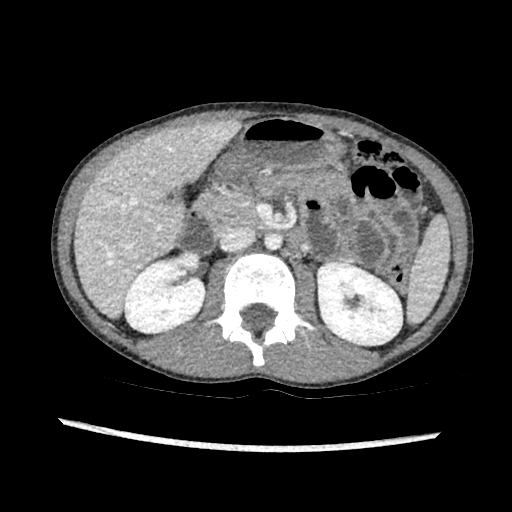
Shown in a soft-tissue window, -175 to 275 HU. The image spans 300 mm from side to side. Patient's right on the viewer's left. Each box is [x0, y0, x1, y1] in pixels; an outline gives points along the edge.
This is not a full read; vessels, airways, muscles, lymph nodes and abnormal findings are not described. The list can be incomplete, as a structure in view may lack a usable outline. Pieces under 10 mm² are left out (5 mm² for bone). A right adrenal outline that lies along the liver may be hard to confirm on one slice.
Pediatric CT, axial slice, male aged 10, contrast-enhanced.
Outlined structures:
Liver: outline 228,120 241,124 204,170 192,181 168,187 162,193 162,199 168,206 181,202 184,207 175,245 138,271 127,287 119,316 107,316 86,293 75,254 78,213 90,186 111,160 144,138 175,128
Gallbladder: [164, 189, 177, 204]
Spleen: outline 437,214 444,216 448,227 447,272 439,294 428,314 420,322 411,324 407,320 409,272 425,232
Stomach: outline 274,117 302,120 332,132 343,141 344,154 331,163 306,168 280,168 252,162 232,179 217,179 213,174 214,164 236,142 245,127 256,120
Pancreas: outline 202,193 219,193 230,197 250,198 255,206 263,227 254,229 247,226 231,226 223,216 211,214 204,207 195,202 196,198
Duodenum: [177, 206, 227, 254]; outline 294,225 299,226 303,234 303,241 297,249 290,247 281,235 271,233 268,231 284,230
Small intestine: outline 365,164 406,166 417,175 421,184 421,210 416,219 417,249 414,253 403,251 385,270 314,256 305,242 298,196 290,190 262,195 247,175 249,171 265,175 293,170 344,171
Large intestine: [349, 138, 406, 165]; [388, 252, 412, 295]
Right kidney: outline 183,253 196,255 198,267 194,272 182,267 180,276 172,283 182,284 193,277 202,281 205,294 198,311 187,321 165,331 147,333 133,328 125,316 125,301 131,284 151,264 175,258
Left kidney: outline 329,262 355,266 382,280 394,291 401,303 402,324 391,339 378,345 360,345 336,335 326,326 318,304 317,273 322,265
Bones: outline 251,254 265,254 283,262 294,282 293,311 313,328 297,325 292,340 266,345 265,334 274,326 277,311 264,302 252,302 243,306 239,310 242,319 240,325 250,333 252,341 262,347 264,362 259,366 254,365 253,354 248,346 243,342 224,338 222,326 214,321 224,312 227,269 242,256
Skin surface: outline 213,102 300,103 351,112 416,143 451,173 467,200 471,216 471,271 459,307 426,346 373,377 340,387 300,389 262,379 191,383 168,377 128,359 102,342 76,317 58,286 51,254 54,212 66,180 93,149 115,134 183,108